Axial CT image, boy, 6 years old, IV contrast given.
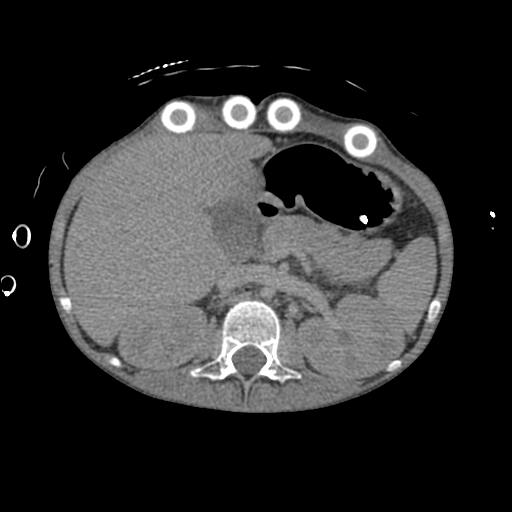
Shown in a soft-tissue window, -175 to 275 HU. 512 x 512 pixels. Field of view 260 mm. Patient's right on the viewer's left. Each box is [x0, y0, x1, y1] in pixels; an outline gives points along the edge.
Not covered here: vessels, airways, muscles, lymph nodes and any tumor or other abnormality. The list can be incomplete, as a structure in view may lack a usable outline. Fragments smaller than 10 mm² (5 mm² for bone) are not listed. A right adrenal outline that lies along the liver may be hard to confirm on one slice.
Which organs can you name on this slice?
Spinal canal, liver, gallbladder, spleen, stomach, pancreas, duodenum, right kidney and left kidney.
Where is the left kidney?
Outline 350,294 376,300 398,320 404,330 403,348 392,361 370,376 330,377 318,371 309,361 300,347 298,331 309,318 332,316 338,302.
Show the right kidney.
Outline 176,308 193,308 205,317 203,341 190,359 172,367 152,369 134,365 121,355 119,338 127,322 141,314.
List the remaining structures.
- Spinal canal: outline 242,347 256,347 263,352 264,362 259,369 252,372 247,372 235,366 233,361 234,353 239,348
- Liver: outline 196,133 253,135 267,140 270,145 265,152 248,160 256,173 256,187 260,191 252,202 224,196 203,208 210,231 229,265 214,272 214,282 203,295 188,302 162,304 138,311 118,328 107,343 101,344 78,319 66,278 67,242 82,198 101,168 126,148 155,136 176,137
- Gallbladder: outline 224,199 234,199 244,203 253,218 256,242 250,256 243,261 232,261 227,257 211,226 210,215 212,209 218,202
- Spleen: outline 419,237 429,237 433,240 435,280 421,317 414,328 408,332 382,302 377,286 379,279 389,271 403,249
- Stomach: outline 306,141 325,144 353,162 387,174 401,194 397,215 379,229 355,232 328,224 301,207 293,210 281,208 258,185 260,167 264,158 277,149
- Pancreas: outline 285,215 309,218 319,225 337,229 343,236 355,233 367,240 390,239 391,255 367,281 334,282 313,257 300,249 285,246 268,252 264,250 262,239 266,229
- Duodenum: outline 259,198 275,204 281,210 281,213 273,219 262,219 258,214 255,204 255,201
- Bones: [61, 298, 70, 309]; [111, 358, 119, 365]; outline 241,302 259,302 273,312 279,326 276,349 279,363 282,367 292,368 300,375 299,377 283,381 267,376 264,378 260,370 267,358 253,343 241,346 232,354 231,361 234,370 229,376 194,377 190,373 196,366 213,364 216,361 222,350 224,323 228,313; [388, 361, 400, 370]; [429, 300, 439, 318]
- Skin surface: outline 221,94 229,94 221,115 228,124 236,127 244,125 253,113 255,98 273,94 291,94 330,112 367,121 376,126 437,188 447,212 453,241 453,269 447,302 431,339 418,357 394,378 372,391 341,403 302,411 247,413 193,407 151,397 120,382 86,357 66,331 50,288 48,244 56,210 71,180 92,157 169,100 188,95